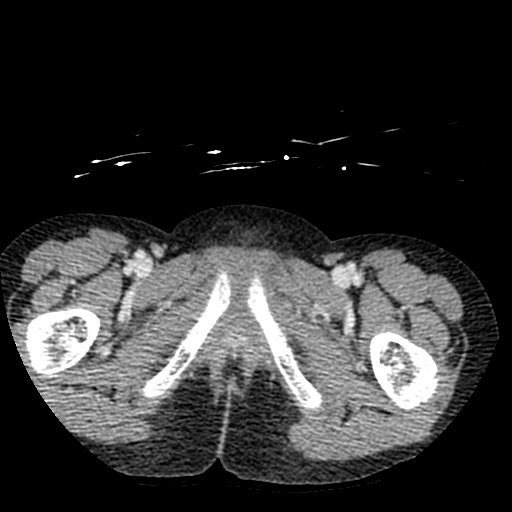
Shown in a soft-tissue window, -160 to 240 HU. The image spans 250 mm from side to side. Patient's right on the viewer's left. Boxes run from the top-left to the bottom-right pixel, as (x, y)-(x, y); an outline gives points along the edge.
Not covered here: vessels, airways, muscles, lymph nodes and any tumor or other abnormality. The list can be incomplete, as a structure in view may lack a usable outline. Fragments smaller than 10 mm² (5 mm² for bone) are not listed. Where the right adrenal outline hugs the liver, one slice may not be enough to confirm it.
Axial CT image, girl aged 7, IV and oral contrast given.
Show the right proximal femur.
Outline (75, 309) (87, 310) (99, 321) (91, 344) (85, 353) (71, 365) (56, 373) (42, 373) (33, 367) (26, 357) (23, 344) (26, 328) (40, 314).
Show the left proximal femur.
Outline (380, 333) (392, 333) (402, 337) (425, 351) (435, 364) (438, 374) (436, 388) (428, 398) (414, 407) (406, 408) (399, 405) (382, 387) (374, 372) (371, 343) (372, 339).
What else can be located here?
- Other bones: outline (223, 273) (227, 278) (229, 287) (226, 308) (207, 333) (193, 355) (193, 358) (183, 367) (171, 384) (163, 389) (159, 395) (146, 395) (144, 388) (147, 383) (169, 363) (182, 341) (188, 336) (189, 331) (198, 322); outline (255, 279) (259, 281) (267, 309) (285, 338) (285, 343) (291, 352) (297, 368) (320, 396) (320, 401) (316, 406) (305, 407) (302, 405) (289, 387) (274, 358) (262, 327) (248, 304) (250, 288)
- Outer skin contour: outline (229, 204) (255, 204) (285, 210) (337, 237) (373, 233) (412, 236) (447, 250) (475, 274) (495, 315) (495, 342) (464, 403) (420, 451) (368, 477) (325, 485) (262, 483) (242, 479) (221, 469) (179, 478) (140, 477) (124, 473) (102, 460) (54, 413) (24, 364) (1, 301) (1, 248) (32, 225) (64, 214) (111, 214) (168, 227) (202, 210)